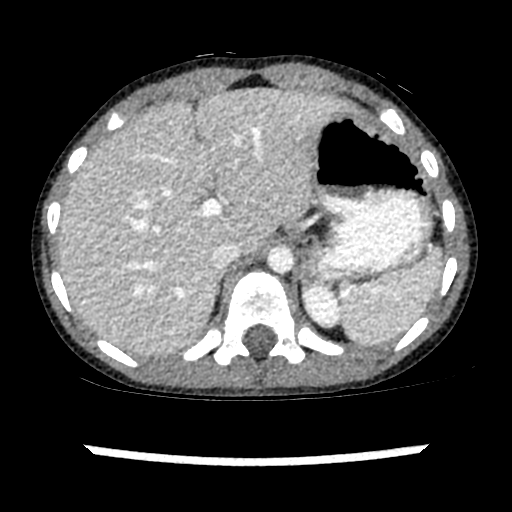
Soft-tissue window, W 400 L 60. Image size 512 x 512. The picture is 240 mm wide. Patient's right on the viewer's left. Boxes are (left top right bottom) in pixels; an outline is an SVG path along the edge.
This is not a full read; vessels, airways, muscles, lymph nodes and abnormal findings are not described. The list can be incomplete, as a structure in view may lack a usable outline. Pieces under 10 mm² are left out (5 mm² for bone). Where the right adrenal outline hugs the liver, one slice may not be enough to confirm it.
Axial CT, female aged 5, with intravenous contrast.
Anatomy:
Spinal canal: (242 323 276 355)
Liver: outline M248 87L308 92L352 106L351 111L327 114L315 127L310 148L311 206L298 222L277 231L258 250L218 270L211 314L195 344L161 355L123 349L83 323L62 278L60 222L70 183L102 142L151 108L174 101L193 106L208 96Z; 106.3 cm²
Spleen: outline M435 245L443 248V262L433 295L421 315L406 330L382 343L363 347L352 342L341 328V298L360 284L418 263Z; 13.0 cm²
Stomach: outline M340 112L360 116L377 125L410 152L425 175L434 209L433 235L418 258L393 271L354 281L324 279L310 265V255L328 227L315 188L314 141L321 123Z; 35.7 cm²
Right adrenal gland: (217 268 225 295)
Left adrenal gland: (299 255 314 280)
Left kidney: (301 282 339 328); 3.1 cm²
Bones: (47 202 60 233); (51 272 70 311); (68 147 86 172); (97 340 136 366); (108 113 123 129); outline M252 272L269 274L281 284L294 323V340L304 353L303 359L298 363H291L283 355L271 356L269 353L278 341L277 334L272 327L259 322L250 325L242 334L241 342L248 351L246 356L236 354L229 363L219 364L214 354L222 345V339L218 345L197 359L186 360L184 353L209 330L216 329L224 337L225 321L234 288L244 276Z; outline M303 327H307L323 340L341 347L343 351L337 355H328L299 343L297 335Z; (380 109 404 134); (395 317 428 350); (421 150 438 177); (441 257 457 295); (442 200 455 231)
Skin surface: outline M280 54L316 56L371 76L393 91L442 146L467 195L477 236L475 274L460 315L441 342L417 363L386 381L359 389L315 397L255 401L169 395L137 389L110 379L78 357L63 341L46 312L36 285L31 253L32 226L38 199L52 167L73 136L108 99L146 74L204 55L256 57Z